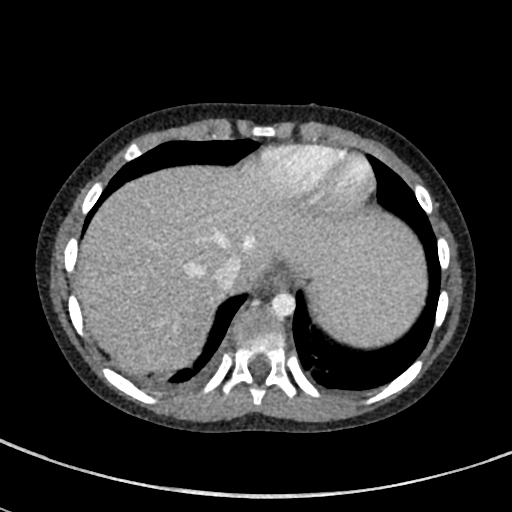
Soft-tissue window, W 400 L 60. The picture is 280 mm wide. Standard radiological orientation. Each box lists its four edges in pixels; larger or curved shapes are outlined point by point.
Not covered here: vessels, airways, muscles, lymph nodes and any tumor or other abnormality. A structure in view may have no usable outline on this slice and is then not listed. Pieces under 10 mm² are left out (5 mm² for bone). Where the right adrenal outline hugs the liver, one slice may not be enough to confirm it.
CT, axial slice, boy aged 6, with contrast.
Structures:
Spinal canal at left=247, top=354, right=271, bottom=380. The right lung is at outline (234, 140) (250, 140) (256, 146) (232, 163) (178, 163) (144, 172) (124, 181) (104, 199) (101, 198) (110, 181) (129, 162) (162, 144) (168, 142) (232, 142); outline (238, 298) (241, 299) (241, 302) (231, 317) (221, 340) (208, 359) (200, 363) (200, 359) (204, 354) (208, 342) (210, 340) (210, 336) (216, 323) (220, 309) (228, 301); about 11.3 cm² on this slice. Left lung: outline (368, 156) (381, 160) (399, 174) (427, 214) (436, 236) (441, 289) (431, 336) (412, 364) (378, 388) (357, 392) (334, 391) (315, 383) (298, 359) (290, 330) (297, 293) (300, 290) (304, 293) (314, 320) (333, 338) (351, 346) (370, 348) (391, 342) (411, 325) (424, 303) (427, 288) (420, 244) (401, 221) (378, 205) (376, 181); about 31.5 cm² on this slice. The heart is at outline (267, 144) (324, 145) (355, 151) (370, 164) (375, 180) (373, 190) (364, 203) (348, 211) (305, 211) (288, 207) (237, 168) (240, 161); about 21.8 cm² on this slice. Esophagus: left=271, top=272, right=291, bottom=290. The liver is at outline (187, 166) (234, 168) (272, 200) (298, 212) (347, 213) (365, 206) (377, 207) (406, 225) (418, 244) (401, 241) (346, 255) (306, 278) (276, 258) (252, 289) (230, 295) (217, 305) (203, 343) (188, 363) (159, 374) (129, 369) (101, 349) (88, 327) (78, 290) (80, 250) (95, 215) (117, 190) (143, 176); about 109.0 cm² on this slice. The spleen is at outline (398, 244) (411, 244) (419, 252) (425, 282) (421, 304) (407, 327) (389, 341) (366, 346) (343, 339) (323, 326) (311, 300) (310, 285) (314, 278) (339, 260); about 26.5 cm² on this slice. Skeleton: left=64, top=240, right=77, bottom=270; left=69, top=297, right=81, bottom=331; left=82, top=184, right=101, bottom=211; outline (107, 369) (111, 370) (130, 382) (136, 388) (150, 397) (153, 401) (150, 403) (141, 401) (116, 387) (108, 380) (104, 374) (104, 371); left=126, top=145, right=139, bottom=158; outline (225, 356) (228, 356) (231, 360) (229, 367) (219, 383) (212, 389) (207, 391) (205, 388) (206, 386) (218, 370); outline (265, 340) (271, 340) (281, 344) (285, 362) (284, 371) (288, 381) (294, 389) (294, 393) (292, 395) (288, 395) (277, 384) (268, 384) (266, 382) (272, 368) (272, 363) (270, 358) (260, 351) (254, 351) (247, 360) (247, 369) (251, 376) (251, 380) (248, 382) (239, 381) (235, 383) (228, 391) (226, 391) (224, 388) (232, 378) (236, 368) (235, 360) (237, 352) (240, 350) (250, 350); left=252, top=390, right=263, bottom=403; left=254, top=128, right=273, bottom=135; outline (293, 357) (297, 361) (299, 368) (305, 378) (317, 392) (316, 395) (311, 395) (307, 393) (297, 383) (287, 363); outline (417, 362) (420, 364) (419, 371) (410, 382) (399, 390) (385, 397) (374, 401) (370, 400) (384, 390) (394, 380); left=416, top=187, right=431, bottom=211; left=436, top=293, right=447, bottom=323; left=438, top=239, right=449, bottom=267. Outer skin contour: outline (208, 102) (319, 104) (356, 112) (401, 134) (440, 174) (469, 232) (475, 262) (475, 295) (469, 325) (455, 357) (438, 381) (413, 404) (384, 419) (334, 431) (197, 432) (152, 423) (114, 407) (90, 390) (71, 368) (48, 325) (36, 283) (38, 235) (52, 200) (82, 160) (117, 129) (157, 110).